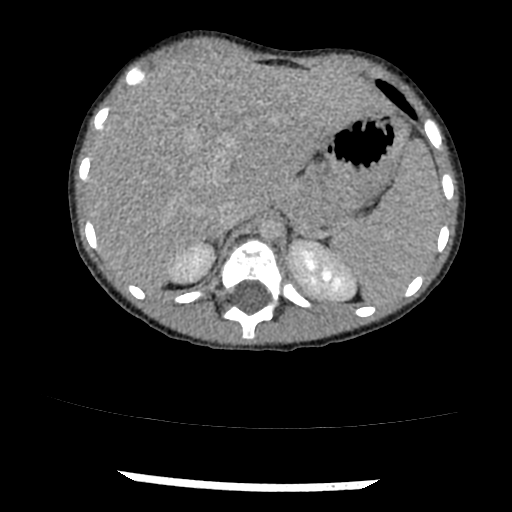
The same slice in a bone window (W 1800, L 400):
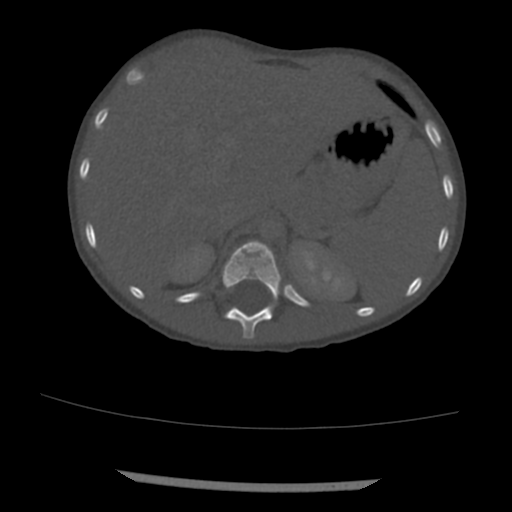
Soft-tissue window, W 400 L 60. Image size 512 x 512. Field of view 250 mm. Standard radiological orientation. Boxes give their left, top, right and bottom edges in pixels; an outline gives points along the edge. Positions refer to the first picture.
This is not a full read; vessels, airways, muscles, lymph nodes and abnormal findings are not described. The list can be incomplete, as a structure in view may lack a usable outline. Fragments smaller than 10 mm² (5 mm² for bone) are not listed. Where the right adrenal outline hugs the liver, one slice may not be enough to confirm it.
Axial CT, boy aged 4, with intravenous contrast.
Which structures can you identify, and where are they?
Liver: outline (198, 59) (227, 60) (276, 70) (345, 74) (369, 87) (391, 110) (363, 113) (334, 129) (322, 140) (309, 161) (295, 173) (276, 205) (186, 247) (169, 263) (168, 279) (164, 284) (154, 289) (140, 287) (123, 280) (112, 270) (94, 231) (89, 205) (94, 147) (113, 109) (158, 67)
Right kidney: left=169, top=243, right=215, bottom=284
Right adrenal gland: left=210, top=230, right=227, bottom=248
Spinal canal: left=232, top=280, right=266, bottom=314
Pancreas: left=283, top=177, right=323, bottom=232
Left kidney: outline (298, 239) (312, 240) (320, 244) (352, 270) (358, 284) (355, 294) (351, 298) (345, 301) (318, 301) (298, 287) (287, 265) (290, 245)
Left adrenal gland: left=289, top=232, right=298, bottom=241
Stomach: outline (376, 113) (394, 114) (409, 129) (397, 169) (371, 202) (349, 217) (329, 220) (324, 215) (324, 200) (314, 185) (314, 170) (325, 157) (328, 140) (336, 131) (352, 120)
Spleen: outline (414, 139) (421, 140) (427, 147) (441, 191) (442, 213) (436, 244) (427, 263) (402, 293) (382, 303) (370, 303) (362, 294) (358, 275) (336, 253) (330, 242) (335, 235) (373, 211) (391, 188) (408, 144)
Left lung: outline (380, 84) (385, 84) (397, 92) (409, 105) (412, 114) (405, 111) (395, 103) (382, 90)
Bones: left=79, top=158, right=90, bottom=179; left=85, top=222, right=96, bottom=248; left=94, top=108, right=108, bottom=129; left=126, top=68, right=143, bottom=84; left=129, top=285, right=144, bottom=299; left=175, top=291, right=200, bottom=303; outline (253, 240) (265, 244) (274, 256) (275, 264) (281, 277) (279, 293) (276, 299) (274, 299) (266, 285) (258, 279) (243, 279) (228, 288) (224, 285) (222, 280) (224, 266) (235, 249); outline (272, 304) (273, 307) (271, 311) (271, 318) (269, 320) (262, 320) (258, 322) (253, 330) (253, 337) (251, 338) (243, 337) (242, 326) (238, 321) (228, 319) (224, 316) (226, 312) (232, 307) (236, 307) (249, 316) (266, 306); left=283, top=284, right=309, bottom=306; left=356, top=306, right=374, bottom=316; left=405, top=276, right=422, bottom=296; left=424, top=120, right=441, bottom=147; left=437, top=226, right=448, bottom=251; left=442, top=174, right=453, bottom=199
Skin surface: outline (190, 30) (223, 32) (282, 49) (347, 48) (368, 52) (390, 62) (420, 90) (445, 124) (457, 152) (464, 183) (465, 212) (461, 239) (453, 261) (443, 278) (419, 304) (383, 327) (336, 343) (284, 351) (229, 350) (170, 337) (126, 311) (101, 287) (80, 256) (70, 219) (68, 176) (80, 127) (96, 98) (128, 61) (152, 44)